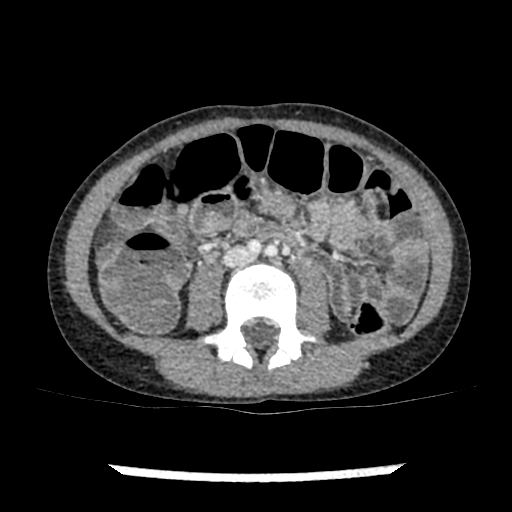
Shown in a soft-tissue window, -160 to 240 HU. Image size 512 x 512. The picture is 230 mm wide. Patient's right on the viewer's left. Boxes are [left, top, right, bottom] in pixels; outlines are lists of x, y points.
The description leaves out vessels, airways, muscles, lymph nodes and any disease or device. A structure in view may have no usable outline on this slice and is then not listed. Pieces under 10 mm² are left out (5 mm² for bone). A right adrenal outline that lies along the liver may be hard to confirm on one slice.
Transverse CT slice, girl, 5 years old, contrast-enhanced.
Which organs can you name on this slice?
Large intestine and small intestine.
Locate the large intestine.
Outline 146,162 169,166 167,175 176,187 177,213 188,229 187,278 176,292 180,303 176,326 153,335 133,331 106,309 99,297 95,258 117,232 109,214 112,202 129,178; outline 241,173 247,173 251,177 253,182 254,190 249,198 252,207 251,211 244,209 232,193 232,182; outline 364,299 369,300 376,305 387,319 389,328 384,333 374,337 362,338 356,337 350,332 350,321 354,317 360,303; outline 371,188 378,188 386,193 388,202 388,218 387,222 384,224 373,222 366,213 365,205 360,196 360,192.
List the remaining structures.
Small intestine: outline 258,122 309,134 326,143 347,145 367,162 388,170 408,191 425,226 428,263 423,291 407,323 402,326 391,324 382,309 367,297 359,301 347,322 341,321 332,309 325,273 314,262 299,258 290,244 280,237 241,236 231,230 202,236 191,232 188,222 178,210 178,185 169,173 179,150 192,140 with a hole 242,171 252,176 262,194 254,208 258,213 290,218 295,206 304,204 311,218 304,233 354,257 364,256 353,245 354,239 372,234 385,235 392,245 394,267 384,274 349,274 341,263 333,261 320,249 300,246 291,234 259,229 254,218 231,195 231,180 with a hole 375,186 388,193 390,218 385,226 372,224 365,217 358,197 360,190
Bones: outline 251,266 269,266 289,277 295,292 296,329 303,336 314,338 303,340 299,345 300,355 287,364 268,367 271,357 279,349 281,329 276,322 265,316 254,316 240,326 246,344 244,349 252,361 250,367 236,363 232,358 223,360 218,355 218,345 205,341 207,337 217,335 226,328 228,319 225,299 228,286 238,271
Skin surface: outline 280,103 328,106 376,126 414,153 443,185 463,224 470,260 467,298 451,339 426,368 410,379 377,393 346,400 204,405 143,395 103,378 70,348 50,304 48,255 57,223 69,200 103,160 157,122 207,106